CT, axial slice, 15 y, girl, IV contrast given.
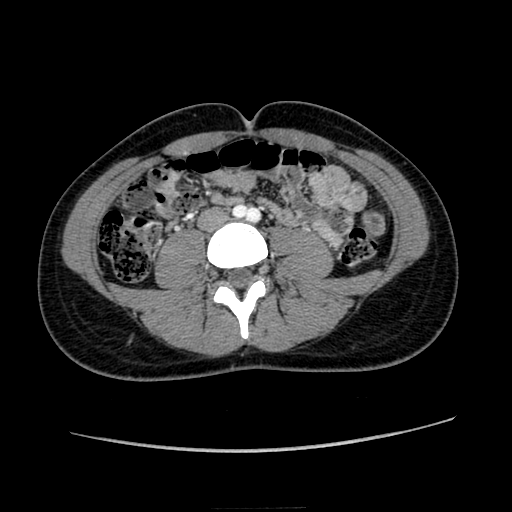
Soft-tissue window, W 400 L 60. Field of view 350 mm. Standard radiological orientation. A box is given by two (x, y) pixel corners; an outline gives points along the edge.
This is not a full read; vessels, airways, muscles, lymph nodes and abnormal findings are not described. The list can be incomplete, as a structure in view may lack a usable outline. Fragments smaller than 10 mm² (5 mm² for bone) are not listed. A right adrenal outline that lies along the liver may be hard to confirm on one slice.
Anatomy:
[{"structure": "small intestine", "location": ["outline (240, 138) (306, 148) (323, 154) (329, 163) (343, 167) (351, 179) (365, 186) (365, 207) (383, 215) (384, 231) (373, 235) (364, 225) (361, 214) (355, 212) (354, 222) (343, 241) (333, 247) (309, 223) (292, 227) (283, 225) (268, 208) (256, 202) (256, 198) (264, 197) (288, 209) (290, 206) (279, 191) (284, 184) (282, 176) (274, 182) (258, 175) (253, 189) (245, 192) (217, 186) (207, 178) (186, 173) (176, 183) (176, 189) (193, 190) (207, 204) (169, 219) (152, 204) (132, 212) (122, 205) (121, 196) (126, 186) (144, 177) (150, 169) (185, 153) (210, 150)", "outline (214, 190) (225, 196) (240, 196) (243, 198) (244, 202) (232, 205) (221, 205) (212, 203) (211, 198) (212, 192)"]},
{"structure": "large intestine", "location": ["outline (112, 208) (119, 209) (126, 220) (129, 220) (138, 211) (148, 208) (155, 210) (160, 216) (162, 230) (157, 245) (151, 253) (151, 268) (148, 274) (139, 281) (126, 282) (118, 278) (113, 271) (112, 261) (99, 249) (100, 220) (104, 213)", "outline (354, 226) (360, 226) (367, 231) (368, 234) (376, 242) (377, 251) (367, 259) (351, 266) (347, 266) (343, 264) (338, 257) (349, 231)"]},
{"structure": "bones", "location": ["outline (233, 222) (248, 224) (260, 233) (267, 248) (267, 255) (263, 259) (250, 265) (229, 268) (218, 267) (208, 259) (208, 244) (212, 236) (220, 228)", "outline (258, 280) (261, 280) (263, 282) (266, 289) (265, 293) (260, 296) (255, 302) (254, 308) (248, 317) (248, 336) (246, 338) (243, 338) (240, 333) (239, 322) (236, 315) (226, 304) (216, 302) (213, 298) (217, 289) (220, 286) (225, 286) (229, 288) (240, 301) (243, 301) (250, 286)"]},
{"structure": "skin surface", "location": ["outline (284, 100) (317, 104) (352, 118) (405, 156) (436, 191) (451, 224) (458, 265) (453, 307) (437, 337) (405, 361) (365, 371) (244, 369) (186, 379) (131, 381) (100, 375) (70, 359) (46, 328) (37, 287) (44, 231) (66, 189) (114, 145) (164, 114) (195, 104) (215, 102) (250, 115) (268, 104)"]}]